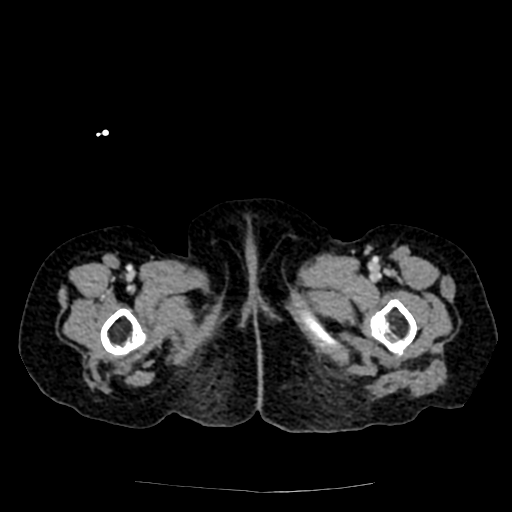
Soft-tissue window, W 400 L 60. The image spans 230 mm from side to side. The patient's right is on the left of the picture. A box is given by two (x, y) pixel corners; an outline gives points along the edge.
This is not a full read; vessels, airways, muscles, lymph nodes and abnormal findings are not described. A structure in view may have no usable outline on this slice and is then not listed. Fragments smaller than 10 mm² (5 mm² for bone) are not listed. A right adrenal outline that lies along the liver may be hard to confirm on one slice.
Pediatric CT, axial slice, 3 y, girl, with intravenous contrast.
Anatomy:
- Upper left femur: (370, 298)-(417, 355)
- Remaining bones: (100, 308)-(145, 355); outline (307, 317) (310, 317) (317, 323) (334, 342) (328, 343) (319, 337) (306, 322) (305, 320)
- Body surface (skin): outline (248, 198) (267, 198) (290, 204) (345, 238) (387, 224) (402, 224) (439, 235) (462, 250) (480, 278) (495, 324) (491, 352) (469, 394) (454, 406) (431, 409) (397, 424) (308, 433) (285, 430) (260, 420) (209, 426) (177, 417) (144, 427) (125, 427) (87, 417) (42, 391) (30, 374) (20, 350) (20, 323) (32, 282) (43, 262) (56, 248) (93, 230) (128, 226) (142, 231) (164, 248) (176, 249) (184, 242) (191, 224) (201, 213) (222, 202)